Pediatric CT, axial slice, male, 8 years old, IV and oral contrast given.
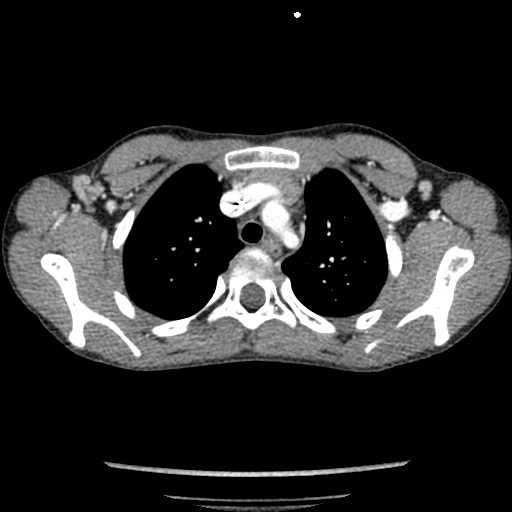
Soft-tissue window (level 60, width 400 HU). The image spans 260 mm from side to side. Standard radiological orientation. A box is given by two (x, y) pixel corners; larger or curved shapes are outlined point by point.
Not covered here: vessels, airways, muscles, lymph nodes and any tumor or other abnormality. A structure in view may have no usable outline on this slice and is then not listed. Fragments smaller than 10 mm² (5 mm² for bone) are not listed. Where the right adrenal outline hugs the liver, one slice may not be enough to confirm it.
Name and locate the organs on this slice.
- Spinal canal: (241, 284)-(264, 308)
- Right lung: outline (187, 166) (202, 166) (215, 177) (221, 188) (217, 207) (234, 222) (236, 239) (241, 246) (216, 275) (213, 292) (205, 303) (190, 315) (173, 319) (141, 307) (132, 298) (126, 284) (124, 250) (146, 205) (171, 177); about 30.9 cm² on this slice
- Left lung: outline (326, 170) (338, 172) (355, 189) (375, 223) (385, 253) (385, 278) (381, 286) (368, 305) (353, 313) (312, 310) (298, 298) (291, 277) (282, 268) (284, 261) (300, 250) (306, 238) (306, 186) with a hole (327, 218) (332, 223) (329, 237) (325, 234) with a hole (330, 255) (336, 258) (330, 268) (308, 270) (321, 261) (326, 262); about 25.2 cm² on this slice
- Thymus: outline (262, 169) (275, 169) (293, 176) (296, 180) (297, 185) (296, 197) (293, 199) (287, 199) (283, 195) (280, 188) (271, 181) (262, 180) (241, 183) (241, 181) (250, 173); about 2.2 cm² on this slice
- Esophagus: (263, 239)-(280, 255)
- Skeleton: outline (46, 254) (59, 255) (69, 262) (74, 273) (78, 299) (91, 311) (113, 322) (139, 350) (139, 355) (135, 355) (124, 340) (111, 328) (93, 320) (88, 320) (83, 325) (84, 344) (82, 346) (75, 345) (69, 339) (73, 326) (71, 312) (59, 284) (41, 265) (40, 260); outline (131, 211) (133, 212) (133, 221) (131, 226) (124, 240) (119, 246) (115, 247) (113, 244) (113, 239) (117, 229) (117, 225); (114, 292)-(133, 317); (153, 318)-(190, 336); outline (252, 250) (258, 250) (266, 256) (266, 262) (259, 259) (258, 267) (261, 268) (263, 278) (272, 281) (276, 294) (284, 306) (292, 313) (294, 312) (281, 292) (282, 284) (287, 278) (297, 300) (311, 312) (330, 323) (333, 331) (328, 333) (314, 331) (301, 323) (295, 314) (295, 324) (292, 327) (274, 317) (263, 321) (254, 328) (244, 325) (230, 315) (213, 320) (208, 319) (228, 297) (229, 281) (235, 269) (244, 263) (254, 267) (256, 257) (250, 254) with a hole (248, 282) (258, 283) (265, 290) (266, 301) (255, 313) (248, 313) (239, 303) (240, 289); (209, 276)-(225, 303); (225, 146)-(299, 169); (357, 310)-(381, 329); (386, 236)-(402, 275); outline (454, 246) (469, 250) (474, 258) (471, 267) (456, 282) (454, 295) (446, 319) (448, 338) (439, 345) (434, 341) (435, 327) (432, 315) (427, 313) (411, 319) (402, 325) (399, 325) (399, 323) (406, 315) (423, 305) (429, 299) (433, 291) (439, 265) (445, 253)
- Outer skin contour: outline (331, 123) (354, 123) (374, 128) (434, 164) (472, 176) (490, 187) (510, 212) (510, 288) (474, 329) (445, 351) (376, 372) (276, 362) (239, 362) (162, 371) (122, 369) (86, 359) (61, 344) (21, 302) (1, 270) (1, 219) (20, 188) (44, 174) (77, 166) (132, 132) (157, 125) (177, 125) (217, 132) (270, 133)